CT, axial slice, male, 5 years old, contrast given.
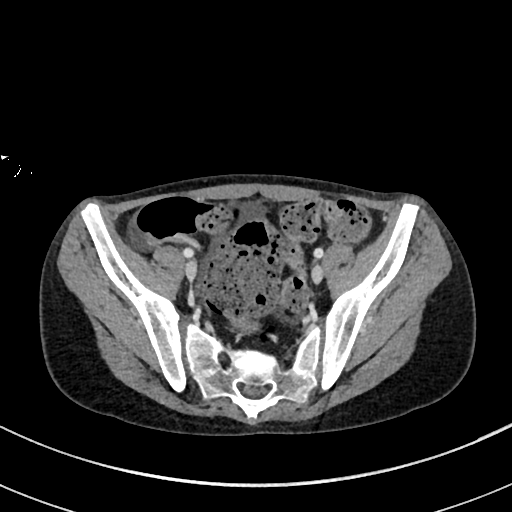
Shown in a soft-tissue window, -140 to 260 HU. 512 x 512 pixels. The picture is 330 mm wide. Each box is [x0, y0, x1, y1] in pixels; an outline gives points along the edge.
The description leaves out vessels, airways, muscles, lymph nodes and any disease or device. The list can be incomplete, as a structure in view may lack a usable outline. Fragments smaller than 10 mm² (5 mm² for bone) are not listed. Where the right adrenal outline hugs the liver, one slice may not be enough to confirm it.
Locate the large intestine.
Outline 170,195 234,205 241,211 238,226 253,218 263,218 278,231 281,230 279,211 283,206 314,197 344,198 357,202 369,212 371,227 361,241 337,242 329,238 322,218 318,238 313,243 300,243 310,290 305,308 295,313 277,304 269,314 256,320 261,324 256,333 244,334 214,313 202,295 203,274 216,246 215,235 195,234 193,237 203,247 199,251 182,242 158,243 137,229 135,218 138,210 153,200.
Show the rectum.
At [257, 322, 277, 344].
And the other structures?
- Bones: outline 89,203 98,207 107,232 127,268 146,288 169,300 179,317 177,327 180,357 185,375 185,385 180,391 174,389 165,377 136,307 111,280 101,264 81,213; outline 191,324 214,338 223,349 254,351 272,357 281,374 293,368 300,345 317,327 319,343 315,384 304,400 282,397 259,411 255,417 248,417 228,395 205,397 190,368 186,352 187,331 with a hole 222,349 235,366 227,374 217,365 217,353 with a hole 238,381 249,385 270,382 273,387 265,397 252,400 240,394 235,386; outline 404,204 418,207 404,259 397,273 367,309 339,375 324,389 321,382 324,373 326,318 334,302 343,293 361,283 374,268 388,244
- Skin surface: outline 219,174 301,176 376,192 405,192 425,200 459,247 473,289 475,346 471,363 460,382 441,399 393,419 342,431 293,436 208,437 158,431 96,413 67,397 46,367 38,318 44,258 65,218 76,205 92,196 123,194